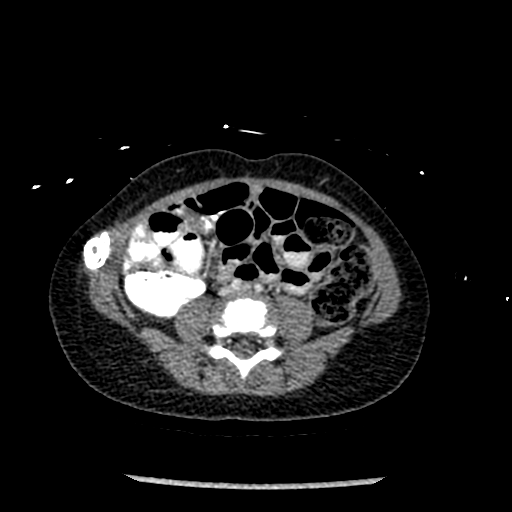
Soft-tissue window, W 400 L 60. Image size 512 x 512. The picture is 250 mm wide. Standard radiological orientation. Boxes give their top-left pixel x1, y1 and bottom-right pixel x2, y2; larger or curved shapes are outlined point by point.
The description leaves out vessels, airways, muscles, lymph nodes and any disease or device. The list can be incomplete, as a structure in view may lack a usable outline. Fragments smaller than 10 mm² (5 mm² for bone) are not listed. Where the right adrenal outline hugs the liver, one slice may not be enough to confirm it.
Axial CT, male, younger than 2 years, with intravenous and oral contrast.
Anatomy:
Small bowel: outline [232, 181, 273, 186, 327, 203, 354, 220, 357, 225, 355, 233, 351, 241, 336, 252, 304, 297, 294, 297, 272, 284, 232, 279, 191, 299, 166, 319, 151, 317, 136, 309, 126, 296, 121, 273, 124, 250, 132, 230, 146, 215, 163, 206]
Large bowel: outline [353, 242, 365, 244, 371, 249, 375, 262, 375, 284, 367, 298, 360, 298, 356, 302, 356, 314, 351, 320, 339, 325, 321, 326, 310, 314, 309, 294, 328, 270, 338, 252]
Bone: outline [269, 340, 273, 341, 273, 344, 280, 353, 272, 360, 262, 359, 251, 367, 244, 377, 242, 377, 236, 365, 226, 357, 215, 358, 209, 353, 210, 348, 216, 345, 220, 345, 223, 348, 229, 350, 237, 358, 249, 359, 259, 351, 266, 349, 266, 342]; x1=213 y1=298 x2=275 y2=337
Body surface (skin): outline [205, 148, 254, 158, 280, 153, 315, 156, 351, 177, 384, 210, 414, 253, 429, 296, 429, 317, 421, 351, 408, 376, 394, 391, 356, 411, 320, 419, 202, 421, 149, 413, 116, 402, 89, 386, 73, 369, 56, 337, 48, 304, 52, 271, 62, 248, 89, 217, 139, 173, 175, 154]